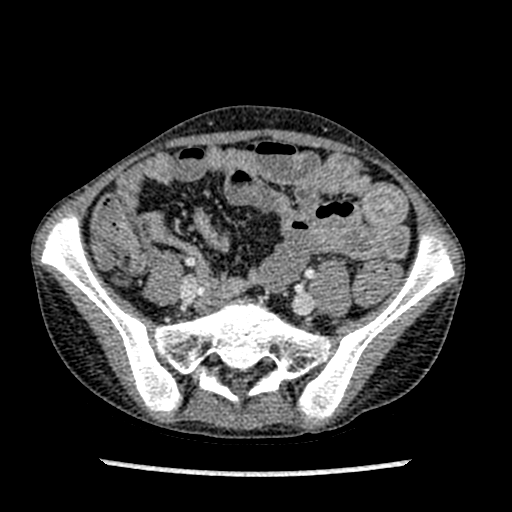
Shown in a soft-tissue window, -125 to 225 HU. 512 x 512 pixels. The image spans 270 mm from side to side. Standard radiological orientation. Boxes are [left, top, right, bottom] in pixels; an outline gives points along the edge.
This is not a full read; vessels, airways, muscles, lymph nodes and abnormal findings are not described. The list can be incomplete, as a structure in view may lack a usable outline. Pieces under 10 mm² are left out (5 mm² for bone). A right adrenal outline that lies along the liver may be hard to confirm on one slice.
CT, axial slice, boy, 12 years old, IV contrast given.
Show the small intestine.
Outline 256,140 280,140 294,145 300,152 312,150 321,163 333,152 348,154 362,162 375,183 388,182 400,188 409,204 402,223 411,229 405,256 399,260 381,256 354,259 336,251 316,251 300,275 281,291 275,292 256,284 205,312 198,312 193,306 206,289 198,281 196,263 189,255 173,247 156,242 159,252 141,276 121,268 101,271 97,267 90,241 94,208 102,197 114,191 116,180 126,169 159,151 173,155 183,148 208,145 238,149.
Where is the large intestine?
At [109, 272, 131, 286]; [352, 259, 401, 304].
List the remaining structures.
Skeleton: outline 72,217 77,221 84,257 99,285 124,313 145,326 156,361 175,382 179,394 175,407 162,410 147,405 135,383 122,336 112,320 61,271 42,261 46,242 54,227 63,219; outline 249,304 273,314 293,328 326,340 329,347 325,359 308,371 282,379 275,390 250,395 254,387 278,369 275,360 268,355 246,367 235,367 216,352 203,358 187,373 159,356 155,337 158,328 192,322 217,313 226,306; outline 202,371 205,373 206,376 213,377 221,386 226,387 233,395 236,396 237,399 232,400 214,391 204,389 200,385 200,374 202,373; outline 424,236 432,236 442,242 453,275 402,312 367,343 340,401 330,414 322,417 306,413 302,409 300,398 307,385 323,371 345,336 372,322 395,299 412,271
Outer skin contour: outline 233,105 305,110 351,130 389,158 424,192 453,230 463,252 461,290 447,336 430,369 399,399 338,429 293,438 233,440 184,434 144,423 110,406 80,383 54,348 42,318 31,246 45,214 63,197 172,126 203,112